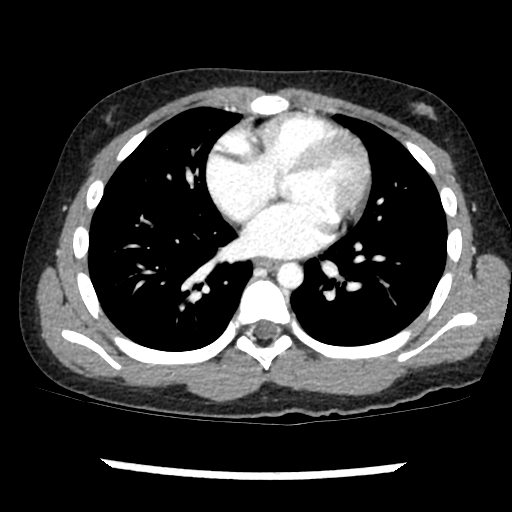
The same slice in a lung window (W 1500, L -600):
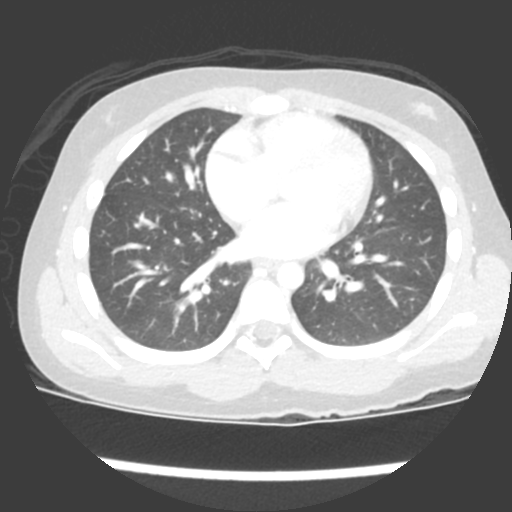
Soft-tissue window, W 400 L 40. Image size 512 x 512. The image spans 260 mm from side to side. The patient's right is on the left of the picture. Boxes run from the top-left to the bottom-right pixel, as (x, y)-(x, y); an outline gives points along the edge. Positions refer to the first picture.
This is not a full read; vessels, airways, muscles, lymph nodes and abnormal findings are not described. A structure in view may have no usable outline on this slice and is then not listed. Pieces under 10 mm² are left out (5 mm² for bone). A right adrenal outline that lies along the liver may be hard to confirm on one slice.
Axial CT image, girl, 10 years old, IV contrast given.
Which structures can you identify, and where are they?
Spinal canal: (254, 320)-(277, 339). The right lung is at outline (195, 108) (214, 108) (240, 117) (213, 142) (203, 171) (207, 193) (235, 236) (212, 251) (212, 255) (181, 283) (179, 291) (186, 295) (175, 304) (177, 313) (180, 314) (189, 304) (194, 305) (212, 290) (209, 276) (217, 266) (248, 262) (251, 273) (225, 328) (211, 342) (194, 349) (157, 349) (130, 338) (106, 314) (90, 276) (90, 227) (104, 189) (118, 167) (157, 128) with a hole (200, 142) (202, 146) (192, 158) (189, 149) with a hole (186, 164) (193, 169) (196, 165) (200, 168) (193, 190) (183, 175) with a hole (141, 213) (156, 225) (150, 228) (142, 224) (136, 228) (133, 224) with a hole (127, 243) (139, 243) (142, 247) (117, 249) with a hole (135, 261) (151, 269) (155, 265) (160, 268) (151, 276) (139, 274) (129, 278) (138, 270) (133, 264) with a hole (142, 277) (149, 280) (131, 297) (135, 283). Left lung at outline (342, 117) (366, 122) (396, 140) (433, 183) (445, 215) (445, 263) (429, 300) (412, 320) (392, 335) (360, 345) (335, 345) (313, 337) (302, 326) (290, 301) (303, 283) (305, 266) (312, 259) (317, 261) (324, 275) (334, 281) (330, 289) (323, 289) (322, 283) (317, 288) (328, 302) (336, 298) (338, 289) (356, 292) (364, 285) (347, 279) (334, 261) (323, 257) (359, 222) (372, 190) (372, 164) (368, 149) (358, 134) (339, 121) with a hole (358, 239) (368, 256) (381, 253) (387, 259) (384, 262) (368, 260) (353, 264) (351, 260) (356, 253) (351, 246) with a hole (376, 275) (390, 284) (390, 293) (397, 304) (395, 306) (375, 277). Heart at outline (295, 110) (331, 120) (360, 141) (369, 163) (369, 190) (356, 222) (323, 250) (303, 258) (258, 256) (248, 250) (212, 198) (206, 181) (208, 159) (218, 140) (241, 122). Esophagus: (252, 257)-(279, 270). Nipple region of the right breast: (105, 110)-(117, 125). Nipple region of the left breast: (411, 101)-(436, 119). Skeleton at outline (63, 330) (74, 331) (89, 338) (99, 345) (114, 361) (119, 364) (120, 367) (118, 369) (113, 367) (97, 352) (87, 346) (66, 339) (61, 334); (73, 227)-(88, 257); outline (80, 273) (87, 276) (95, 292) (98, 302) (97, 317) (94, 317) (90, 313) (79, 292) (77, 285) (77, 276); (86, 181)-(103, 208); outline (259, 280) (267, 280) (279, 289) (284, 298) (289, 320) (281, 323) (260, 318) (249, 323) (240, 322) (230, 341) (215, 355) (203, 361) (179, 364) (142, 362) (128, 355) (115, 342) (114, 339) (119, 337) (146, 348) (165, 352) (185, 352) (203, 348) (218, 339) (231, 322) (237, 321) (244, 292); (117, 130)-(145, 160); outline (284, 335) (290, 339) (291, 344) (281, 353) (277, 354) (272, 358) (267, 369) (256, 358) (247, 352) (241, 350) (237, 346) (238, 339) (242, 336) (245, 336) (257, 348) (269, 348) (272, 347) (274, 343); (251, 96)-(287, 114); outline (293, 321) (306, 335) (312, 339) (331, 346) (366, 346) (389, 339) (404, 331) (409, 332) (409, 335) (404, 343) (397, 349) (380, 356) (368, 358) (333, 358) (324, 355) (302, 341) (294, 332) (292, 327); outline (464, 312) (469, 312) (475, 315) (476, 320) (473, 324) (456, 325) (451, 327) (414, 355) (403, 361) (398, 360) (400, 354) (414, 350) (419, 347) (432, 337) (455, 315); (407, 142)-(435, 173); outline (447, 273) (451, 275) (451, 285) (447, 297) (437, 312) (432, 317) (428, 318) (431, 301) (436, 287) (441, 279); (440, 187)-(456, 216); (447, 229)-(462, 261). Outer skin contour: outline (193, 68) (359, 72) (421, 88) (451, 108) (471, 137) (497, 200) (510, 220) (510, 302) (489, 358) (474, 381) (402, 405) (352, 415) (290, 415) (225, 421) (170, 417) (110, 407) (64, 389) (43, 373) (22, 336) (19, 288) (28, 237) (62, 150) (83, 116) (106, 96) (153, 76).